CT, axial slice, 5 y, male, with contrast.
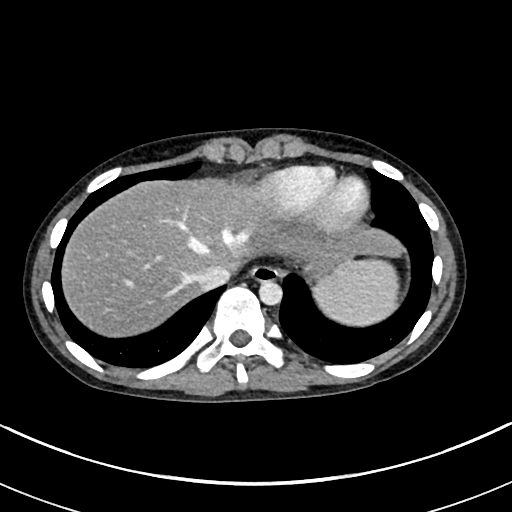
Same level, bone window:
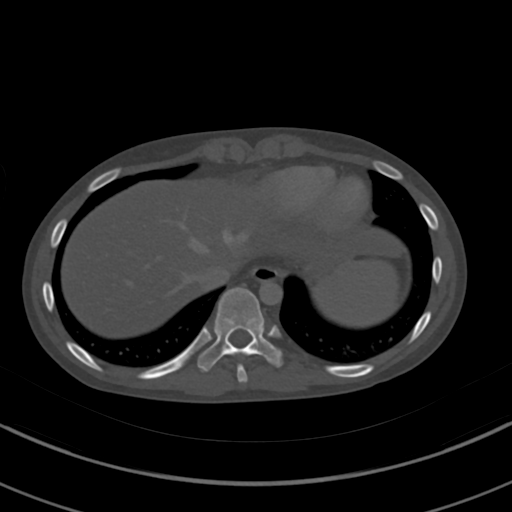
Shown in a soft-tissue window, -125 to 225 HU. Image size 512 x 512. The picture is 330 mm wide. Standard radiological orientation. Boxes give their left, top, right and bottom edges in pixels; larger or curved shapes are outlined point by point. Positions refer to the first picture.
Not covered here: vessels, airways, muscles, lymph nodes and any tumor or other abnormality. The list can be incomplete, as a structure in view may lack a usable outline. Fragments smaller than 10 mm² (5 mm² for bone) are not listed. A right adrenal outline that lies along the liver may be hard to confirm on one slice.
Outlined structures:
| Label | Position |
|---|---|
| Spinal canal | left=231, top=330, right=249, bottom=346 |
| Right lung | outline (194, 163) (197, 167) (183, 177) (145, 179) (107, 198) (79, 221) (65, 244) (59, 269) (63, 298) (75, 318) (103, 338) (124, 339) (151, 332) (191, 301) (213, 290) (221, 290) (198, 333) (173, 357) (147, 367) (116, 365) (100, 359) (71, 337) (60, 319) (54, 299) (52, 270) (68, 223) (93, 192) (118, 178); 29.3 cm² |
| Left lung | outline (371, 170) (400, 184) (413, 199) (427, 225) (433, 254) (429, 296) (413, 326) (394, 345) (361, 361) (329, 361) (303, 349) (282, 326) (280, 307) (287, 277) (296, 276) (303, 281) (312, 305) (324, 319) (354, 330) (377, 326) (392, 317) (406, 301) (412, 286) (412, 258) (407, 246) (394, 233) (374, 223) (377, 216) (372, 208) (372, 181) (368, 174); 39.1 cm² |
| Heart | outline (308, 161) (342, 166) (359, 175) (367, 184) (370, 196) (367, 214) (360, 225) (344, 237) (315, 242) (290, 239) (275, 230) (260, 210) (256, 197) (260, 178) (277, 166); 31.1 cm² |
| Esophagus | left=251, top=266, right=277, bottom=281; 1.5 cm² |
| Liver | outline (172, 180) (217, 180) (252, 186) (261, 217) (286, 240) (324, 244) (374, 229) (394, 238) (401, 245) (402, 254) (399, 257) (352, 255) (317, 280) (307, 274) (300, 260) (290, 255) (252, 255) (234, 271) (222, 265) (197, 271) (193, 279) (201, 292) (150, 329) (119, 337) (91, 329) (73, 312) (63, 288) (64, 254) (73, 233) (93, 211) (125, 190) (143, 182); 106.0 cm² |
| Spleen | outline (360, 259) (381, 260) (395, 269) (398, 276) (397, 299) (391, 312) (382, 319) (365, 325) (350, 325) (324, 314) (314, 298) (312, 289) (339, 264); 18.8 cm² |
| Bones | left=42, top=282, right=53, bottom=311; left=50, top=219, right=66, bottom=247; outline (66, 342) (72, 342) (83, 349) (102, 370) (99, 371) (81, 362) (71, 353) (66, 346); outline (116, 168) (119, 168) (120, 171) (115, 178) (92, 191) (88, 191) (88, 187) (93, 180) (105, 172); outline (204, 327) (207, 328) (211, 336) (211, 339) (196, 349) (180, 368) (158, 378) (143, 379) (138, 377) (140, 373) (156, 366) (159, 366) (179, 355) (193, 342); outline (237, 287) (248, 290) (257, 299) (264, 320) (262, 336) (281, 351) (282, 363) (276, 366) (259, 354) (225, 354) (207, 371) (203, 371) (198, 367) (198, 357) (216, 340) (214, 322) (218, 303) (225, 292) with a hole (238, 328) (246, 330) (252, 337) (251, 341) (242, 348) (237, 348) (228, 340) (229, 335); left=237, top=364, right=247, bottom=382; left=268, top=325, right=280, bottom=336; left=326, top=364, right=373, bottom=378; outline (375, 161) (383, 162) (396, 169) (401, 174) (401, 179) (395, 179) (377, 170) (373, 164) (373, 162); outline (427, 311) (431, 313) (428, 323) (421, 333) (409, 343) (408, 342) (416, 323); left=420, top=203, right=438, bottom=229; left=432, top=256, right=442, bottom=283 |
| Skin surface | outline (247, 128) (303, 128) (352, 136) (385, 150) (414, 170) (445, 205) (463, 246) (465, 290) (450, 330) (429, 355) (407, 371) (368, 387) (333, 395) (196, 403) (125, 395) (82, 382) (43, 347) (26, 313) (22, 291) (24, 265) (38, 227) (79, 180) (121, 152) (173, 136) |